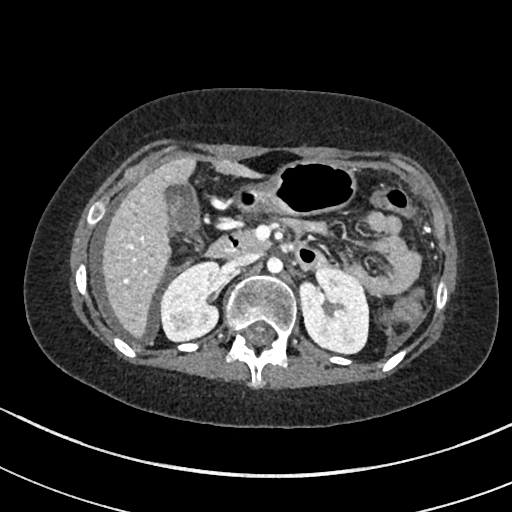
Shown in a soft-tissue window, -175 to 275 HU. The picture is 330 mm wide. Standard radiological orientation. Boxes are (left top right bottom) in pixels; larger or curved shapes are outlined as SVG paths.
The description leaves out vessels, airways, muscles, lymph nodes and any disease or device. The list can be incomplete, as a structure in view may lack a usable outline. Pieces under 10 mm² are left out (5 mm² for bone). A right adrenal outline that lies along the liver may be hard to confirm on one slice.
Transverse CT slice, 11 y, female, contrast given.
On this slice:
- Spinal canal: (246 323 272 346)
- Liver: outline M184 158L193 159L196 163L188 179L169 181L162 188L163 216L171 251L151 297L143 333L137 337L122 324L108 297L103 271L108 227L122 201L139 182L161 166Z; outline M222 159L230 160L241 164L263 175V177L251 178L242 175L229 174L217 171L215 167L217 163Z
- Gallbladder: (164 181 199 232)
- Stomach: outline M305 160L329 162L350 171L356 180V190L351 201L333 211L303 216L247 212L235 206L234 194L240 187L265 182L283 166Z
- Pancreas: outline M251 229L255 230V238L257 240H269L270 245L267 249L260 252L251 253L244 248L241 239L236 232Z
- Duodenum: (207 233 242 259); (280 244 288 252); (293 240 325 270)
- Small intestine: outline M282 217L298 218L311 222L324 221L327 225V235L326 236L317 232H305L298 238H296L294 231L280 220V218Z; outline M373 211H378L385 216H397L401 221V227L397 234L404 239L410 251L417 252L421 257V267L417 279L408 288L396 294L372 293L364 287L357 276L346 270L348 266L356 263L362 266L370 276L378 277L388 274L392 268L390 262L380 253L369 249L373 242L391 235L389 232L374 231L369 228L366 217Z
- Large intestine: (370 186 415 219); outline M418 287H421L424 290L423 297L420 301L422 311L420 315L412 323L399 322L386 326L380 322V314L384 311L393 310V304L398 297H405L413 289Z
- Right kidney: outline M206 261L216 262L219 266V273L209 285L206 297V301L218 309L217 322L212 329L198 337L172 341L166 335L161 319V301L164 292L178 275L192 266Z
- Left kidney: outline M319 268H335L346 272L361 285L368 306V331L364 346L356 353L345 354L326 349L314 341L306 329L299 285L309 282L318 286L315 274Z
- Skeleton: (76 265 86 293); (88 203 103 223); (114 338 134 357); (178 343 197 351); outline M252 276H268L279 280L289 288L295 299V318L285 346L286 366L268 362L261 369L263 382L255 386L252 384L251 370L244 361L237 358L227 360L237 335L245 340L244 345L252 350L257 358L264 350H269L279 337L272 325L264 319H256L240 329L228 323L227 306L232 292L237 285Z; (330 356 350 364); (383 351 405 371); (436 282 446 307)
- Outer skin contour: outline M208 88H280L369 98L415 117L449 147L465 174L483 221L493 255L499 295L493 344L483 363L466 381L413 407L356 423L297 429L221 427L171 419L136 409L79 382L50 360L32 335L24 306L26 261L46 206L85 152L123 116L164 96Z